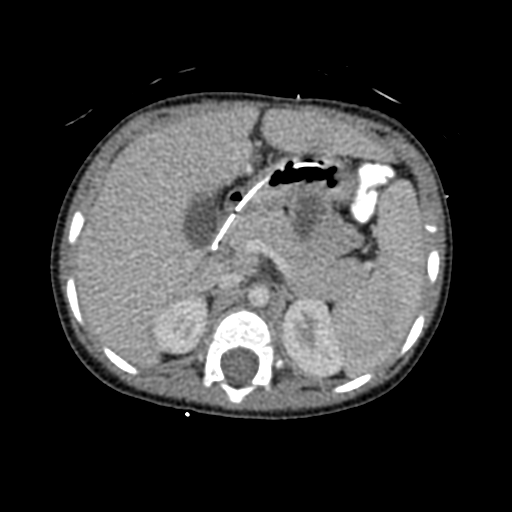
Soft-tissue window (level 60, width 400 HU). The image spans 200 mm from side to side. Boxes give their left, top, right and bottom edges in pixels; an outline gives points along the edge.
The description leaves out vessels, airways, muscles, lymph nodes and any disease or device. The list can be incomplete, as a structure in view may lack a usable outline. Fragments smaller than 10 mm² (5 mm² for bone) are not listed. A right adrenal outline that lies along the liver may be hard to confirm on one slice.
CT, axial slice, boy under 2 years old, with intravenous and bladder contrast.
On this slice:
Spinal canal: left=220, top=346, right=259, bottom=384
Liver: outline (243, 106) (261, 110) (248, 134) (252, 149) (247, 165) (226, 186) (189, 195) (179, 215) (179, 233) (187, 247) (196, 252) (202, 251) (224, 273) (210, 289) (174, 297) (152, 314) (149, 334) (162, 360) (149, 369) (138, 367) (102, 343) (84, 318) (76, 285) (76, 253) (82, 230) (114, 158) (131, 141) (172, 120); outline (268, 107) (292, 108) (334, 116) (379, 142) (390, 150) (398, 161) (387, 162) (335, 153) (286, 152) (276, 149) (268, 144) (260, 133) (260, 120); about 46.2 cm² on this slice
Gallbladder: left=182, top=192, right=220, bottom=250; about 2.7 cm² on this slice
Spleen: outline (400, 178) (406, 178) (413, 186) (419, 210) (425, 259) (419, 307) (395, 352) (376, 367) (349, 377) (344, 371) (344, 355) (332, 309) (335, 303) (372, 277) (379, 256) (377, 220) (380, 194); about 15.8 cm² on this slice
Stomach: outline (306, 154) (334, 156) (352, 168) (357, 181) (347, 203) (300, 197) (279, 207) (264, 208) (255, 206) (249, 200) (244, 184) (250, 177) (281, 158); about 7.0 cm² on this slice
Pancreas: outline (257, 208) (281, 210) (299, 247) (310, 260) (328, 265) (344, 258) (356, 257) (367, 267) (369, 276) (360, 285) (333, 300) (297, 296) (288, 286) (293, 273) (289, 264) (264, 241) (253, 237) (245, 242) (243, 249) (257, 257) (257, 272) (246, 275) (226, 269) (218, 259) (241, 218); about 8.9 cm² on this slice
Duodenum: outline (237, 185) (240, 185) (243, 188) (247, 200) (253, 206) (253, 208) (241, 216) (222, 252) (217, 257) (210, 259) (206, 256) (206, 252) (214, 241) (220, 228) (222, 222) (222, 204) (224, 198) (228, 191); about 2.1 cm² on this slice
Small intestine: outline (298, 199) (317, 199) (330, 202) (346, 221) (365, 235) (364, 244) (329, 263) (311, 259) (300, 245) (292, 224) (282, 208); about 5.2 cm² on this slice
Large intestine: left=239, top=138, right=264, bottom=178; outline (364, 161) (387, 164) (396, 170) (397, 176) (380, 191) (377, 198) (375, 213) (366, 224) (361, 225) (351, 217) (348, 211) (348, 206) (356, 191) (359, 180) (354, 169) (360, 162); about 3.5 cm² on this slice
Right kidney: outline (191, 294) (203, 296) (207, 304) (207, 321) (199, 342) (191, 351) (183, 354) (174, 355) (161, 351) (152, 337) (151, 323) (153, 317) (165, 305); about 4.1 cm² on this slice
Left kidney: outline (297, 298) (319, 300) (327, 307) (341, 350) (342, 365) (338, 372) (326, 377) (311, 375) (301, 370) (287, 354) (282, 343) (280, 329) (286, 310); about 5.7 cm² on this slice
Skeleton: left=67, top=279, right=81, bottom=321; left=69, top=212, right=83, bottom=242; outline (105, 348) (119, 356) (134, 368) (136, 371) (135, 373) (130, 373) (118, 367) (106, 355) (104, 351); outline (243, 310) (254, 313) (267, 326) (270, 340) (266, 345) (271, 347) (273, 356) (269, 381) (267, 385) (255, 385) (252, 382) (258, 371) (260, 359) (252, 349) (238, 345) (227, 349) (219, 359) (223, 379) (214, 380) (207, 386) (204, 383) (205, 368) (208, 350) (214, 340) (216, 329) (227, 316); left=222, top=384, right=253, bottom=402; left=335, top=374, right=370, bottom=392; left=402, top=316, right=423, bottom=352; left=427, top=251, right=439, bottom=281
Outer skin contour: outline (206, 91) (319, 97) (367, 105) (395, 117) (426, 150) (438, 174) (450, 218) (452, 257) (448, 293) (438, 325) (416, 363) (394, 387) (377, 398) (344, 410) (302, 418) (238, 418) (194, 412) (142, 400) (112, 388) (90, 372) (71, 347) (55, 303) (51, 250) (57, 218) (75, 174) (99, 140) (136, 109) (170, 95)